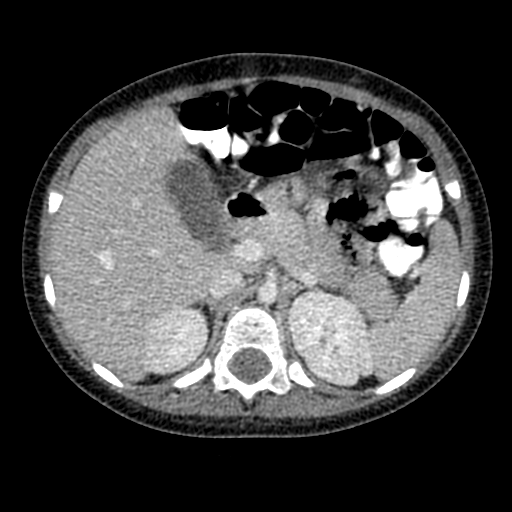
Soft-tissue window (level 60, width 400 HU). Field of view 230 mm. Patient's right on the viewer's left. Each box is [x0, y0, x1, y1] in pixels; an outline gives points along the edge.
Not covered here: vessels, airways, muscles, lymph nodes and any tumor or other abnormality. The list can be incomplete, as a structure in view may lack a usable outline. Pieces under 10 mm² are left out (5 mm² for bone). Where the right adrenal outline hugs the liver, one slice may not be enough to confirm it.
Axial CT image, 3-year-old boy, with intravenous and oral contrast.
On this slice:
Vertebral canal: [230, 352, 270, 381]
Liver: outline 158,106 171,114 183,144 199,158 199,163 196,163 176,157 166,165 162,186 167,201 182,229 215,255 226,256 227,262 225,269 211,280 207,298 174,305 149,320 143,335 146,370 138,381 129,382 87,356 70,337 61,316 54,280 53,242 60,208 82,157 104,134 135,114; area 56.3 cm²
Gallbladder: outline 177,160 195,165 203,174 230,242 230,247 226,252 218,253 211,249 189,233 180,220 166,190 166,174 169,167; area 6.9 cm²
Spleen: outline 442,220 451,224 461,256 452,321 439,343 424,359 382,379 374,366 373,330 393,316 416,290 432,231; area 14.3 cm²
Stomach: [262, 175, 308, 211]; area 2.6 cm²
Pancreas: [253, 211, 309, 267]; [350, 271, 398, 319]; area 7.6 cm²
Duodenum: [223, 189, 273, 236]; area 3.2 cm²
Small bowel: outline 333,104 343,104 362,112 366,132 364,157 381,164 386,171 384,201 396,224 395,230 375,245 379,269 355,271 347,282 345,295 323,285 308,268 311,238 306,221 298,210 311,196 307,178 302,173 295,173 254,188 229,167 231,162 244,157 249,149 249,140 234,125 243,108 250,107 274,126 290,110 299,108 316,120; area 33.6 cm²
Large bowel: outline 267,79 326,90 383,110 408,126 428,147 439,173 443,210 427,232 423,255 405,275 394,277 389,274 378,255 377,245 390,237 398,225 386,201 388,172 382,163 366,156 367,123 360,108 333,102 314,118 297,106 270,124 246,104 237,114 233,128 248,146 245,153 235,160 218,162 201,145 193,146 185,141 174,114 180,101 217,90 242,88; area 29.3 cm²
Right kidney: outline 186,306 201,310 205,316 207,324 205,346 199,355 184,368 171,373 156,373 151,370 146,361 144,349 146,328 150,321 161,312; area 6.9 cm²
Left kidney: outline 309,291 339,296 361,312 371,338 372,372 369,376 362,376 352,385 340,386 320,380 306,367 292,345 288,313 293,300; area 12.7 cm²
Bone: [44, 275, 55, 305]; [49, 192, 62, 212]; [93, 363, 122, 387]; [174, 359, 211, 387]; outline 247,308 263,310 273,319 280,336 278,339 286,362 285,369 297,362 313,383 312,386 308,387 296,382 286,371 290,385 283,393 266,388 246,398 235,388 216,388 214,362 224,342 226,327 236,313 with a hole 247,346 261,349 272,363 272,369 265,377 249,385 232,375 226,365 235,351; [376, 368, 415, 393]; [445, 181, 459, 198]; [457, 272, 469, 306]
Body surface (skin): outline 242,52 299,54 338,60 400,84 430,105 448,125 473,164 485,195 491,227 491,283 483,316 471,342 454,366 420,397 388,415 352,428 301,438 214,439 175,435 145,427 115,413 80,389 51,357 28,311 22,282 22,236 26,211 40,170 65,132 96,103 144,76 184,62